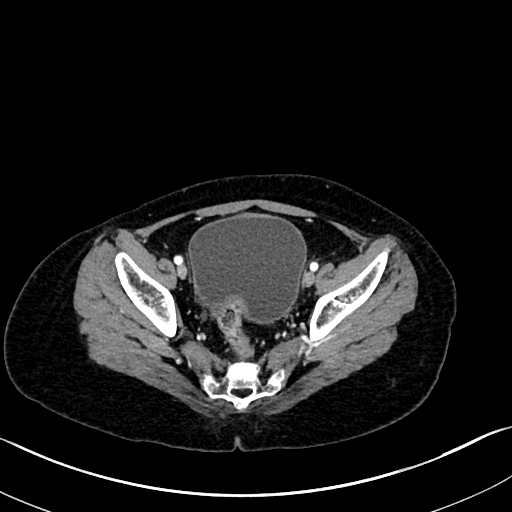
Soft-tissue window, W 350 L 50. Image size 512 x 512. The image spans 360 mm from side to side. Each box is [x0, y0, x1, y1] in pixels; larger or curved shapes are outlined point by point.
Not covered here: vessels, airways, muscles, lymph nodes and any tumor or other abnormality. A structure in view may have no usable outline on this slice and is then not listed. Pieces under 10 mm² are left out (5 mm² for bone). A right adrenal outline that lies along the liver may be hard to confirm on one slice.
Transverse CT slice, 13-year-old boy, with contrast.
Anatomy:
[{"structure": "urinary bladder", "location": ["outline 254,214 274,216 289,222 301,233 306,245 293,302 281,317 270,322 249,317 244,302 238,298 210,305 200,299 194,285 189,251 194,234 215,221"]},
{"structure": "rectum", "location": ["outline 231,300 240,300 245,307 245,312 241,317 241,326 254,349 254,353 246,359 239,357 218,326 217,322 211,316 214,308 217,305"]},
{"structure": "skeleton", "location": ["outline 121,252 128,255 144,273 170,293 173,298 176,314 176,329 172,336 163,333 135,305 126,293 115,264 115,258", "outline 242,362 255,365 257,370 256,376 262,385 265,385 276,371 282,370 284,377 278,391 270,395 264,395 253,399 247,405 240,408 230,400 222,397 211,397 204,386 204,380 206,377 210,376 214,381 219,382 227,375 231,366 with a hole 233,387 248,387 252,389 253,392 246,398 235,398 229,393", "outline 382,252 387,254 385,266 377,285 368,298 340,320 321,339 315,341 304,339 303,337 310,339 310,321 317,301 322,296 350,282"]},
{"structure": "outer skin contour", "location": ["outline 240,174 308,174 339,182 407,221 438,254 453,279 457,307 439,377 430,394 416,409 383,429 329,445 209,453 128,441 97,431 50,411 16,388 1,357 1,337 22,287 46,256 72,236 150,200 192,184"]}]